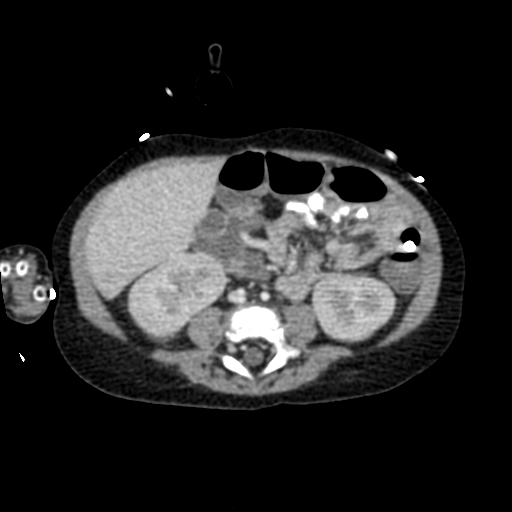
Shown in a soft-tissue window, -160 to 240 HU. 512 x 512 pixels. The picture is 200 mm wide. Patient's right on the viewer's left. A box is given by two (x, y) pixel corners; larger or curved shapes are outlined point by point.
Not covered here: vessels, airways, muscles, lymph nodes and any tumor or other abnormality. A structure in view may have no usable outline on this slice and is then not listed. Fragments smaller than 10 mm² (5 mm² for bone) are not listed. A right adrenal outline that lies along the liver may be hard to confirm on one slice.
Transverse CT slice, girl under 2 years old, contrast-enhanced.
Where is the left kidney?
Outline (336, 273) (380, 279) (393, 291) (396, 304) (391, 317) (365, 340) (347, 342) (333, 339) (324, 332) (316, 317) (311, 302) (313, 287) (322, 276); area 7.1 cm².
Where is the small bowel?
Outline (317, 191) (350, 204) (374, 204) (393, 192) (417, 222) (423, 235) (423, 250) (392, 249) (366, 267) (320, 276) (303, 301) (286, 298) (273, 284) (266, 266) (266, 254) (247, 249) (240, 233) (244, 231) (264, 238) (266, 218) (277, 218) (284, 202) (304, 199); area 17.2 cm².
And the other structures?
- Liver: outline (222, 158) (224, 160) (217, 170) (211, 193) (187, 247) (153, 264) (114, 298) (103, 298) (87, 270) (84, 237) (105, 192) (122, 178) (141, 170) (168, 164) (208, 163); area 17.4 cm²
- Right kidney: outline (188, 252) (204, 255) (216, 262) (223, 270) (225, 286) (210, 304) (191, 317) (169, 340) (157, 343) (130, 316) (127, 308) (128, 292) (139, 278) (157, 264) (171, 256); area 9.0 cm²
- Large bowel: outline (253, 149) (274, 150) (304, 160) (364, 166) (376, 172) (389, 190) (380, 201) (369, 203) (342, 201) (319, 188) (306, 197) (291, 200) (264, 194) (260, 210) (264, 216) (263, 227) (253, 232) (241, 230) (239, 238) (248, 252) (265, 256) (270, 278) (260, 281) (231, 275) (213, 257) (192, 249) (191, 243) (196, 230) (209, 239) (219, 238) (226, 231) (229, 217) (214, 198) (218, 173) (230, 154); (378, 250)-(422, 295); area 17.9 cm²
- Gallbladder: (199, 209)-(227, 237)
- Bone: (1, 264)-(10, 276); (16, 262)-(27, 274); (34, 286)-(45, 301); (223, 356)-(249, 376); outline (253, 306) (270, 310) (277, 320) (277, 326) (283, 330) (285, 344) (299, 350) (297, 355) (289, 357) (284, 364) (268, 372) (264, 371) (276, 355) (274, 343) (272, 341) (261, 335) (247, 336) (234, 341) (226, 334) (227, 332) (235, 332) (231, 326) (234, 313)
- Body surface (skin): outline (288, 127) (336, 132) (390, 155) (424, 184) (451, 220) (461, 244) (465, 266) (461, 317) (446, 351) (416, 377) (387, 391) (364, 397) (254, 410) (206, 409) (134, 401) (110, 395) (86, 382) (69, 366) (46, 325) (18, 319) (1, 305) (4, 301) (0, 277) (1, 247) (45, 242) (87, 183) (138, 141) (169, 133) (241, 137)